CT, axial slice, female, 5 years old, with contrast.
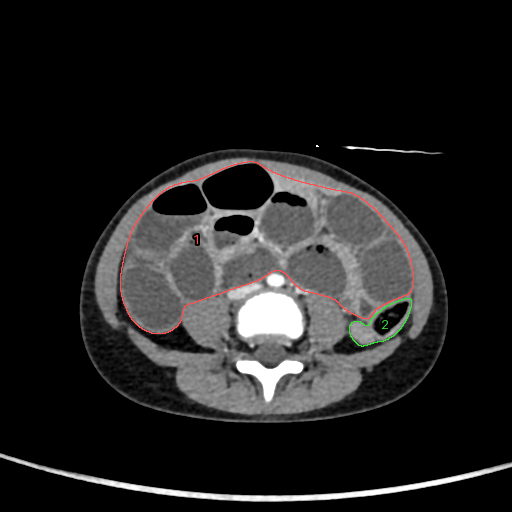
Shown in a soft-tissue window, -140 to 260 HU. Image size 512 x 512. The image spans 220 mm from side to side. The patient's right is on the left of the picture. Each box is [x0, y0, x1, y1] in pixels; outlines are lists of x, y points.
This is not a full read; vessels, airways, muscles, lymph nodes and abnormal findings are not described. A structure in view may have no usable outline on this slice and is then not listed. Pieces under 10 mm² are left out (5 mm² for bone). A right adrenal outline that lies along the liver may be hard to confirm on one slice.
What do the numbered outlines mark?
1: small intestine
2: large intestine
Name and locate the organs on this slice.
Small intestine: outline 247,161 257,162 295,180 351,192 366,201 403,241 412,266 411,291 380,306 369,318 362,318 330,297 300,289 283,272 275,270 251,283 186,305 178,325 168,332 151,333 139,327 129,316 120,291 123,257 136,221 150,202 169,186 197,180
Large intestine: outline 404,298 411,299 411,307 405,322 393,336 383,341 363,346 358,345 352,339 349,333 349,325 351,322 360,321 367,325 371,318 382,308
Bones: outline 238,360 256,361 268,369 275,368 285,360 298,361 303,366 302,369 297,373 285,373 282,375 275,384 271,398 267,401 264,397 262,383 253,374 241,372 236,366; [238, 292, 302, 338]
Skin surface: outline 219,151 296,152 331,162 373,186 413,223 433,251 443,275 447,293 447,326 433,366 412,390 382,407 332,419 292,423 225,423 146,407 119,393 101,376 88,355 80,328 81,284 98,238 119,208 147,183 186,160